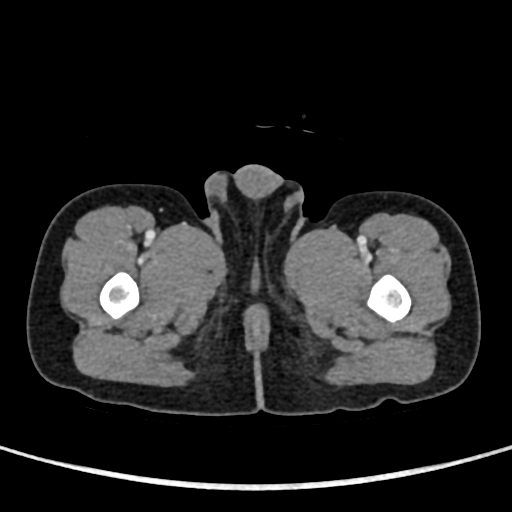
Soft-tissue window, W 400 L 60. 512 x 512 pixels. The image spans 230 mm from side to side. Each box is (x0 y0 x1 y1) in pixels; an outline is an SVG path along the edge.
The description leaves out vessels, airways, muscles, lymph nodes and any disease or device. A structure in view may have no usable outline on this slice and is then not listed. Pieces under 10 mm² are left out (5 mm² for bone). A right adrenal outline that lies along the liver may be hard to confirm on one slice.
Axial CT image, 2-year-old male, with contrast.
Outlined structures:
Gonads (testes): (205 173 227 193); (286 191 303 204); 1.1 cm²
Bones: (99 272 138 318); (367 275 410 322)
Skin surface: outline M252 165L270 169L293 182L307 207L316 213L352 194L395 191L423 197L438 205L455 221L471 254L480 310L477 355L460 384L423 401L386 404L361 411L301 417L263 414L194 417L102 403L59 387L39 372L28 347V296L41 242L63 206L87 190L120 183L160 185L197 200L205 189L202 187L205 178L213 171Z